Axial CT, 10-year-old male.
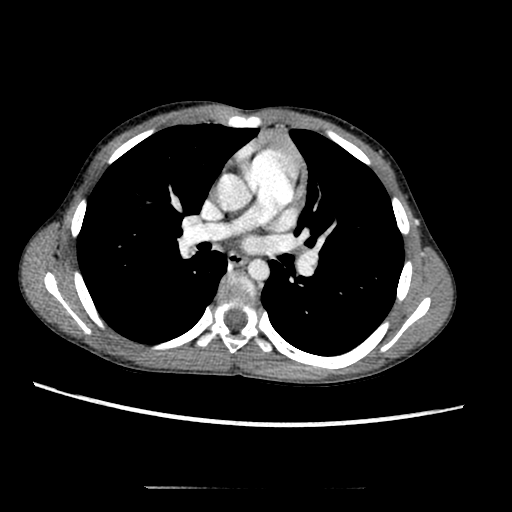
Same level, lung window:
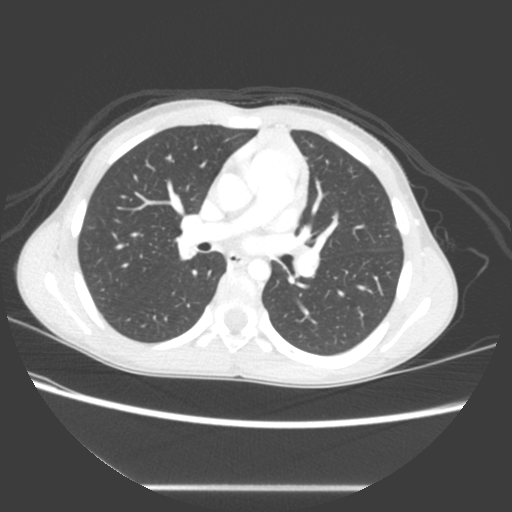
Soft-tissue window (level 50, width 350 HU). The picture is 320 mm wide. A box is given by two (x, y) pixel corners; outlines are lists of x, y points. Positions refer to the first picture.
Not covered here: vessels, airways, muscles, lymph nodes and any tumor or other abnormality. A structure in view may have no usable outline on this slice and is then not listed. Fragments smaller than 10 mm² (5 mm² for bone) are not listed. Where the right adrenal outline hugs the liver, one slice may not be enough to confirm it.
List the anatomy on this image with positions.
Right lung: outline (198, 124) (256, 131) (225, 160) (196, 213) (184, 214) (180, 198) (167, 183) (167, 203) (182, 215) (181, 233) (175, 239) (179, 257) (189, 260) (200, 251) (198, 246) (207, 242) (210, 252) (220, 252) (225, 257) (225, 272) (200, 317) (186, 331) (156, 343) (137, 341) (119, 333) (102, 316) (84, 280) (78, 261) (78, 237) (88, 201) (104, 173) (129, 150) (167, 128). Heart at outline (263, 146) (275, 146) (290, 154) (304, 179) (301, 207) (291, 237) (282, 251) (272, 254) (255, 254) (242, 249) (209, 226) (201, 216) (208, 194) (222, 170) (232, 160). Spinal canal at (225, 308)-(247, 330). The esophagus is at (228, 250)-(247, 268). Thymus at outline (264, 127) (278, 127) (283, 128) (287, 131) (288, 136) (297, 148) (307, 167) (306, 185) (304, 172) (295, 157) (288, 150) (273, 143) (267, 143) (253, 147) (229, 159) (237, 150) (253, 139) (258, 134) (259, 130). The left lung is at outline (292, 130) (308, 130) (326, 138) (377, 177) (389, 197) (395, 227) (403, 243) (403, 264) (395, 297) (386, 315) (362, 341) (333, 355) (311, 353) (287, 341) (274, 328) (262, 302) (271, 262) (278, 262) (290, 271) (287, 280) (291, 284) (298, 277) (313, 277) (320, 261) (320, 251) (338, 224) (338, 217) (334, 215) (312, 245) (307, 244) (312, 235) (308, 225) (296, 233) (306, 206) (309, 172) (306, 158) (290, 134) with a hole (316, 181) (320, 184) (322, 198) (312, 213) (317, 197). The skeleton is at outline (48, 272) (54, 277) (56, 281) (56, 286) (62, 299) (90, 330) (89, 333) (85, 332) (82, 329) (60, 301) (49, 292) (44, 282) (44, 278); outline (82, 201) (85, 204) (85, 210) (80, 228) (78, 232) (74, 235) (71, 230) (71, 222) (77, 207); outline (76, 273) (79, 274) (81, 277) (89, 294) (97, 316) (101, 322) (100, 326) (90, 317) (79, 298) (74, 280); outline (149, 130) (151, 130) (150, 134) (110, 162) (109, 159) (112, 154) (121, 145) (135, 136); outline (207, 308) (211, 313) (211, 323) (199, 334) (190, 340) (174, 347) (156, 348) (157, 346) (173, 340) (189, 331) (201, 319); outline (224, 304) (231, 304) (223, 312) (223, 322) (229, 331) (225, 335) (227, 338) (233, 340) (246, 339) (246, 336) (243, 335) (241, 332) (248, 322) (248, 315) (244, 307) (246, 306) (252, 310) (255, 313) (257, 320) (255, 324) (257, 333) (255, 335) (250, 336) (243, 345) (238, 347) (236, 343) (229, 343) (230, 346) (235, 349) (233, 352) (230, 351) (225, 344) (222, 336) (218, 332) (205, 345) (198, 344) (198, 342) (201, 339) (212, 333) (211, 328) (215, 323) (216, 310); (229, 116)-(259, 126); outline (264, 312) (266, 313) (267, 319) (272, 328) (287, 343) (303, 352) (321, 357) (335, 357) (346, 354) (359, 346) (380, 326) (385, 323) (388, 325) (382, 338) (363, 357) (345, 367) (324, 368) (299, 362) (279, 351) (259, 326) (259, 322); (259, 342)-(270, 351); outline (329, 132) (336, 134) (361, 150) (369, 160) (369, 163) (362, 161) (349, 152) (335, 141) (329, 135); outline (427, 297) (430, 299) (427, 311) (422, 316) (411, 323) (386, 350) (382, 351) (382, 347) (396, 335) (420, 303); outline (395, 198) (399, 201) (404, 209) (408, 220) (409, 229) (406, 233) (402, 232) (397, 224) (393, 207) (393, 200); (397, 262)-(412, 299). The outer skin contour is at outline (186, 100) (219, 102) (244, 109) (294, 106) (319, 110) (349, 122) (378, 142) (401, 170) (423, 220) (451, 270) (456, 298) (445, 326) (420, 350) (386, 371) (362, 381) (324, 387) (278, 385) (242, 377) (138, 373) (97, 359) (59, 337) (30, 308) (20, 290) (18, 267) (26, 244) (63, 201) (85, 160) (108, 133) (146, 110).